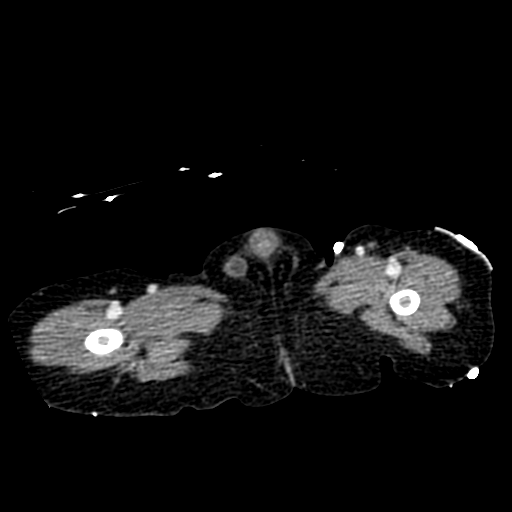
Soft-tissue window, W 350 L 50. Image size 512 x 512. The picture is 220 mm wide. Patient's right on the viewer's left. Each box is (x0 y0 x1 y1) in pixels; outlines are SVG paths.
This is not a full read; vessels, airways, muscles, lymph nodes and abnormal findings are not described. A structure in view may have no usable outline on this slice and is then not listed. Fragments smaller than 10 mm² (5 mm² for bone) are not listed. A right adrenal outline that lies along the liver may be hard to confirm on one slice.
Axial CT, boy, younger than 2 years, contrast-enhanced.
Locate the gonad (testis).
At (223 256 247 277).
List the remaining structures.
- Bones: (85 329 122 354); (389 289 419 315)
- Skin surface: outline M378 225L447 230L467 239L487 260L492 282L493 342L483 364L466 379L435 386L388 376L372 388L351 395L296 393L264 405L225 403L159 416L85 415L60 409L42 395L14 337L12 317L18 305L33 292L55 282L118 268L152 275L185 272L195 268L224 240L255 228L288 230L320 249H329L358 228Z